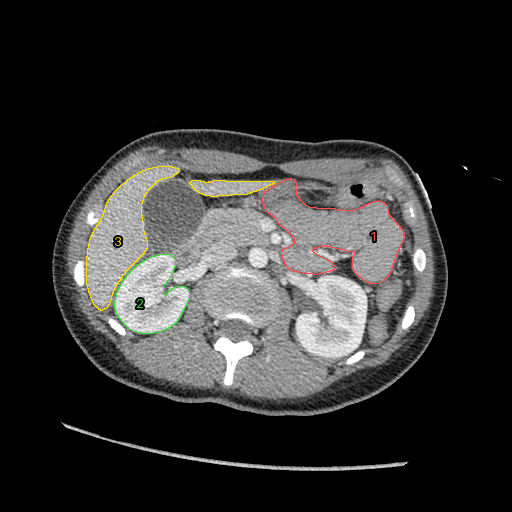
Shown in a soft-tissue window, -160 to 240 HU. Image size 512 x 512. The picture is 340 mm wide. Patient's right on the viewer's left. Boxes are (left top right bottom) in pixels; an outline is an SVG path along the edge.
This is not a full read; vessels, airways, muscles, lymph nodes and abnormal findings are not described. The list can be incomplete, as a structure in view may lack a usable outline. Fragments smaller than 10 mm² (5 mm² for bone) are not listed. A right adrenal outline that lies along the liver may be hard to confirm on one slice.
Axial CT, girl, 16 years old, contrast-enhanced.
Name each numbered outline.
1: small intestine
2: right kidney
3: liver
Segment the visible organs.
- Spinal canal: (223 318 249 340)
- Liver: outline M157 166H172L179 171L157 181L145 194L141 214L147 248L122 276L107 307L100 310L93 304L86 284V256L90 236L113 192L138 172Z; (189 180 274 196); 29.8 cm²
- Gallbladder: outline M168 179H178L189 186L200 199L204 214L195 231L183 245L171 250H159L150 244L144 222L143 205L150 190L158 183Z; 14.8 cm²
- Stomach: (333 178 379 207); 4.5 cm²
- Pancreas: (215 209 268 245); 6.8 cm²
- Duodenum: outline M219 207L226 209L219 212L214 220V237L211 242L200 249L198 257L187 265H181L178 263L174 255L175 253L193 237L198 230L206 213L213 208Z; 4.6 cm²
- Small intestine: outline M289 178L296 182L298 197L310 207L353 210L378 200L387 205L388 213L403 230L404 238L391 271L383 281L369 283L363 280L352 268L353 251L325 245L312 250L331 261L334 269L312 274L293 271L286 266L281 251L294 239L265 210L262 197L267 189Z; 36.0 cm²
- Large intestine: outline M391 278H399L402 281V289L396 301L385 314L386 330L389 336L382 343L373 347L369 344L367 325L369 321L380 312L376 302V291L378 286Z; 5.5 cm²
- Right kidney: outline M159 254H170L175 259V266L163 287V293L175 286H184L189 291V299L177 321L170 327L154 333L136 332L129 329L118 317L114 308L116 292L123 279L137 264Z; 18.4 cm²
- Left kidney: outline M327 275L341 276L354 281L364 290L367 300L359 345L349 353L334 358L309 352L300 342L295 328L296 318L301 313L316 315L323 324L327 323V317L316 299L317 281Z; 18.8 cm²
- Bones: (74 261 84 285); (88 212 97 223); (109 319 125 334); outline M221 337H225L235 344L240 341H247L252 346L251 353L240 358L235 365L232 376V382L229 385H226L224 383V377L227 366L225 356L220 351L214 348V344Z; (227 313 251 322); (231 268 252 277); (346 351 363 364); (402 306 414 328); (410 208 413 216); (414 250 425 270)
- Skin surface: outline M182 128L231 130L305 142L364 140L393 150L412 168L425 188L441 238L447 265V289L443 309L429 343L398 379L371 397L328 413L261 415L216 403L173 401L135 389L106 375L86 356L66 326L54 291L52 255L60 224L83 186L118 150L151 132Z